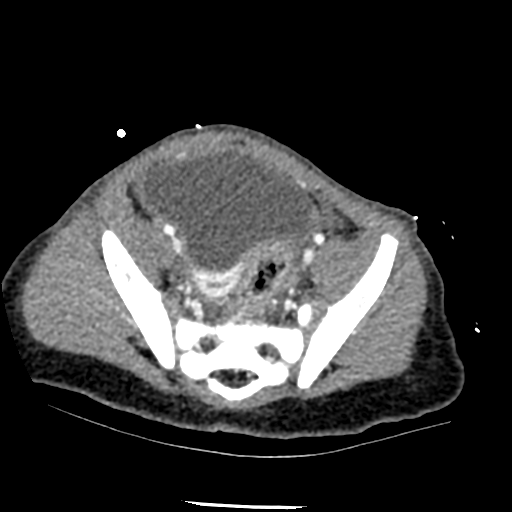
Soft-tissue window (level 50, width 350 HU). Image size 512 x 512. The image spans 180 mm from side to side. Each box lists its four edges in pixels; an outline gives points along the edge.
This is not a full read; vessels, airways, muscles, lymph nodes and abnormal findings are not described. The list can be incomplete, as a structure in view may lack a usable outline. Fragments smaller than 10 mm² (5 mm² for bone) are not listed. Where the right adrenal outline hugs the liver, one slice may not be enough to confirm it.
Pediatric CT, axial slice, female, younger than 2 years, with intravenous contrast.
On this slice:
Urinary bladder at outline (230, 149) (247, 152) (298, 188) (313, 204) (316, 217) (313, 227) (306, 233) (261, 242) (230, 269) (210, 272) (191, 260) (181, 230) (150, 206) (144, 193) (144, 179) (149, 172) (166, 164). Uterus and cervix: outline (241, 263) (243, 264) (244, 268) (237, 284) (227, 293) (217, 298) (208, 297) (203, 294) (197, 287) (192, 275) (193, 270) (199, 270) (207, 274) (222, 274) (230, 271). Large intestine at outline (288, 240) (297, 243) (295, 259) (265, 309) (254, 317) (228, 319) (223, 313) (224, 305) (239, 285) (254, 252) (266, 244). Bones at outline (107, 230) (117, 237) (141, 273) (160, 294) (170, 322) (174, 345) (174, 365) (171, 368) (164, 367) (160, 363) (113, 284) (102, 248) (102, 236); outline (181, 318) (211, 328) (232, 322) (235, 325) (249, 323) (297, 329) (302, 335) (303, 348) (298, 359) (289, 363) (272, 343) (264, 341) (256, 345) (256, 352) (264, 360) (272, 364) (283, 363) (288, 374) (278, 384) (265, 385) (239, 400) (229, 400) (210, 389) (209, 378) (231, 389) (238, 389) (259, 376) (240, 367) (214, 369) (206, 377) (196, 379) (187, 375) (180, 366) (180, 357) (187, 350) (180, 348) (175, 338) (175, 327) with a hole (214, 333) (221, 343) (207, 355) (191, 349) (197, 345) (201, 336); outline (384, 234) (390, 235) (398, 243) (389, 275) (380, 294) (309, 386) (301, 388) (298, 385) (300, 367) (313, 333) (329, 308) (342, 300) (367, 272) (376, 257); left=298, top=306, right=311, bottom=325. The skin surface is at outline (211, 123) (235, 124) (263, 132) (301, 152) (347, 187) (399, 209) (414, 222) (439, 273) (462, 361) (461, 386) (450, 402) (427, 415) (352, 435) (280, 441) (192, 431) (155, 423) (49, 385) (32, 373) (1, 309) (1, 303) (4, 303) (1, 271) (32, 238) (106, 172) (168, 134).